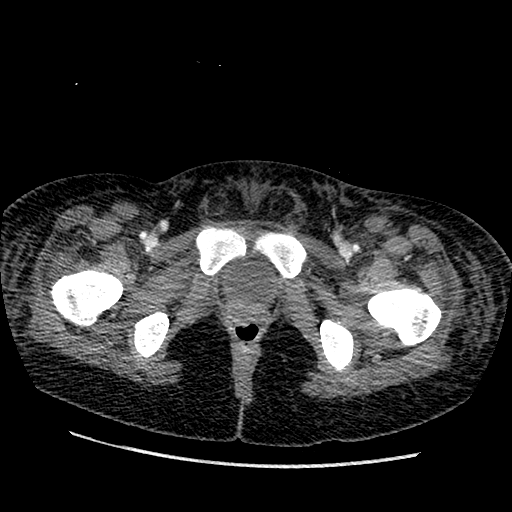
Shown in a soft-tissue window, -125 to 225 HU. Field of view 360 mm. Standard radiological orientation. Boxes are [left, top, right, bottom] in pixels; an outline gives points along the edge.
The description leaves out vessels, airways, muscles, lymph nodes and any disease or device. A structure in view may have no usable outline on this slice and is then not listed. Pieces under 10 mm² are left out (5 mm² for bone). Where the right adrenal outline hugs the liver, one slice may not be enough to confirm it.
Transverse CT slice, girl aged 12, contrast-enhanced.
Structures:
| Label | Position |
|---|---|
| Right proximal femur | outline 84,271 109,274 116,278 122,286 119,298 110,307 98,313 96,321 91,325 83,325 64,316 52,296 52,289 58,281 |
| Urinary bladder | outline 247,254 253,254 269,264 277,277 277,288 271,303 265,308 255,311 244,310 231,305 223,297 221,289 222,273 225,267 236,258 |
| Rectum | outline 246,315 256,317 263,326 263,336 260,343 256,347 251,349 242,349 236,346 230,340 227,330 228,324 232,319 |
| Left proximal femur | outline 405,289 428,296 438,307 440,313 439,320 432,332 424,340 411,345 404,344 399,337 398,331 377,321 368,309 368,301 374,294 |
| Other bones | outline 158,312 165,314 168,319 169,324 167,327 167,331 160,346 153,353 145,357 140,354 134,344 134,334 136,329 135,325 145,317; outline 211,228 216,230 230,230 240,236 244,240 245,253 232,257 213,274 206,274 200,267 201,252 196,239 203,230; outline 268,234 281,234 291,236 297,240 304,249 305,255 301,262 300,270 293,277 285,277 270,257 262,249 256,246 257,241; outline 325,320 329,320 336,324 338,323 345,328 352,337 353,347 351,359 340,370 327,360 323,352 323,348 321,345 322,343 320,340 320,326 |
| Skin surface | outline 228,160 284,162 317,170 363,188 432,200 465,214 497,241 511,260 510,296 487,363 462,403 431,421 391,435 351,443 290,448 159,435 65,403 37,386 14,339 1,295 1,217 7,207 30,190 69,176 105,172 158,181 195,166 |